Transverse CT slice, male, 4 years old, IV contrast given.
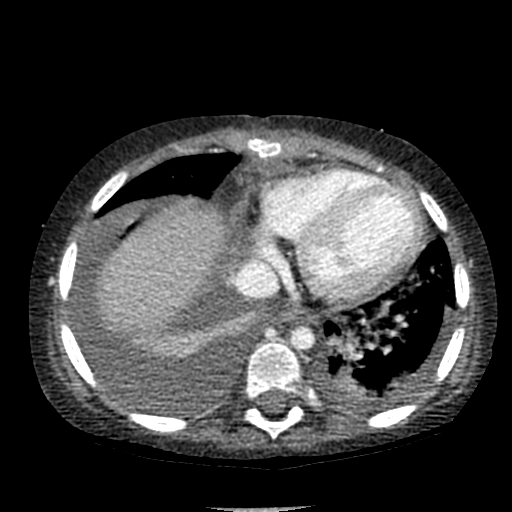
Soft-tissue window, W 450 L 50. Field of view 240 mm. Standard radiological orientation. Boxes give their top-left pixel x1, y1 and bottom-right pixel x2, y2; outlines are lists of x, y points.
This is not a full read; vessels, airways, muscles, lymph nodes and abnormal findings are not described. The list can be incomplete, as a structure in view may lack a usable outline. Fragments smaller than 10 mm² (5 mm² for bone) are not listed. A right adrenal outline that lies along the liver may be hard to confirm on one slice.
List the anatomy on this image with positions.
| Label | Position |
|---|---|
| Spinal canal | x1=259 y1=391 x2=286 y2=413 |
| Right lung | outline [223, 152, 232, 152, 239, 159, 209, 197, 169, 193, 133, 200, 100, 213, 101, 208, 127, 182, 166, 160, 180, 156] |
| Left lung | outline [435, 236, 443, 238, 451, 256, 455, 306, 446, 314, 439, 339, 425, 362, 379, 395, 360, 385, 352, 376, 352, 365, 362, 356, 362, 349, 348, 325, 346, 312, 393, 286] |
| Heart | outline [312, 164, 340, 164, 387, 176, 406, 186, 418, 200, 425, 220, 423, 242, 412, 264, 391, 285, 358, 299, 323, 303, 290, 295, 264, 278, 254, 266, 238, 229, 238, 212, 243, 198, 254, 184, 266, 177] |
| Esophagus | x1=278 y1=306 x2=311 y2=322 |
| Liver | outline [192, 209, 215, 212, 225, 225, 223, 246, 202, 285, 187, 306, 161, 327, 142, 332, 116, 327, 104, 316, 98, 302, 97, 281, 104, 264, 120, 245, 136, 233] |
| Bones | x1=59 y1=244 x2=76 y2=297; outline [63, 326, 66, 326, 72, 333, 79, 350, 89, 368, 91, 377, 94, 382, 93, 384, 89, 383, 78, 372, 70, 360, 62, 341]; outline [121, 173, 125, 174, 125, 178, 120, 186, 98, 208, 93, 209, 92, 202, 98, 192, 112, 178]; x1=133 y1=414 x2=184 y2=431; x1=246 y1=343 x2=298 y2=396; outline [295, 407, 299, 408, 302, 412, 300, 418, 285, 429, 280, 431, 275, 437, 273, 437, 267, 430, 257, 426, 246, 418, 247, 412, 251, 409, 255, 409, 265, 420, 269, 422, 281, 422, 288, 416, 288, 413]; x1=249 y1=140 x2=280 y2=156; x1=308 y1=390 x2=316 y2=403; outline [403, 406, 413, 406, 414, 408, 404, 418, 396, 423, 380, 427, 375, 427, 370, 424, 371, 419, 378, 414]; x1=421 y1=193 x2=446 y2=229; outline [459, 329, 463, 330, 463, 337, 459, 352, 451, 368, 447, 374, 441, 379, 438, 375, 438, 368, 440, 362, 444, 356, 446, 349, 452, 338, 452, 335]; x1=454 y1=265 x2=469 y2=306 |
| Skin surface | outline [222, 114, 309, 115, 374, 128, 421, 150, 453, 182, 473, 214, 487, 247, 495, 283, 497, 320, 485, 367, 464, 403, 446, 422, 404, 439, 346, 453, 255, 460, 210, 459, 93, 435, 69, 423, 47, 399, 32, 360, 28, 296, 36, 247, 56, 202, 78, 171, 117, 139, 160, 122] |